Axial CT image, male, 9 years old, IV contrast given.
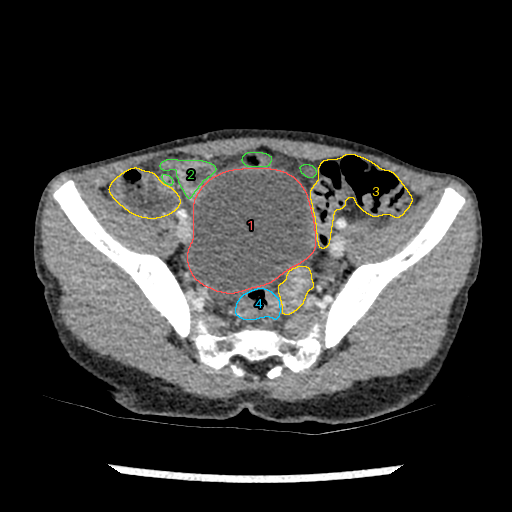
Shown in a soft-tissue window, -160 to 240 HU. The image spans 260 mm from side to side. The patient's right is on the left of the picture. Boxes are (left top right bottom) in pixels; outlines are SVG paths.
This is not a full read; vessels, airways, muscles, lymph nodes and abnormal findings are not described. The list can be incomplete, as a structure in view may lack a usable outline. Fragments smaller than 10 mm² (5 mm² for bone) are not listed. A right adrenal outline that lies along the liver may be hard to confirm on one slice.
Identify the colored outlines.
1: bladder
2: small bowel
3: large bowel
4: rectum
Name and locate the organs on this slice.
| Structure | Location |
|---|---|
| Large bowel | outline M134 167L154 173L164 184L171 187L179 196L180 203L178 207L167 215L147 218L135 215L120 205L110 194L109 186L117 176Z; (278 266 313 314); outline M345 154H355L393 172L411 195L412 201L399 217L389 214L372 216L349 197L345 205L334 212L329 243L321 248L317 241L310 190L318 179L320 163Z |
| Small bowel | outline M166 159L202 160L213 164L216 169L210 176L202 182L192 196L188 198L178 182L176 171L174 169L163 170L160 168V163Z; (161 174 173 185); (241 152 271 166); (299 164 316 177) |
| Bladder | outline M242 168L280 170L301 184L313 216L315 247L306 259L271 282L226 293L203 285L189 269L187 252L193 238V203L209 179L228 170Z |
| Rectum | (235 288 280 319) |
| Bone | outline M69 180L74 183L88 210L106 233L126 249L153 255L166 265L189 308L190 325L187 335H180L153 306L133 278L87 240L70 221L53 195Z; outline M199 322L212 336L224 338L229 334H237L245 330H264L295 342L306 338L317 325L315 339L320 345L319 352L308 367L299 371L289 368L283 357L277 354L260 359H250L240 353L232 354L226 364L216 369L202 361L200 357V350L195 339L201 333L198 327Z; (231 366 242 375); (267 367 281 378); outline M446 188L453 189L465 201L441 239L426 254L393 277L340 340L335 345L326 347L328 313L352 274L362 265L385 261L402 251L428 221Z |
| Body surface (skin) | outline M235 128L295 130L333 136L420 168L450 174L472 190L481 219V254L477 274L456 337L439 373L428 389L407 406L373 419L341 425L281 424L250 415L216 421L149 416L129 409L64 349L52 324L34 263L36 212L49 182L70 168L179 138Z |